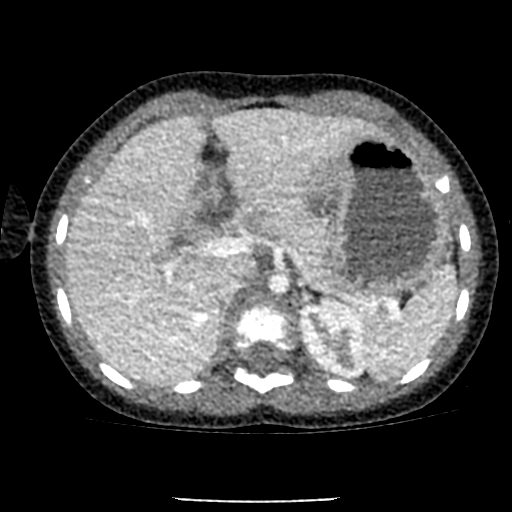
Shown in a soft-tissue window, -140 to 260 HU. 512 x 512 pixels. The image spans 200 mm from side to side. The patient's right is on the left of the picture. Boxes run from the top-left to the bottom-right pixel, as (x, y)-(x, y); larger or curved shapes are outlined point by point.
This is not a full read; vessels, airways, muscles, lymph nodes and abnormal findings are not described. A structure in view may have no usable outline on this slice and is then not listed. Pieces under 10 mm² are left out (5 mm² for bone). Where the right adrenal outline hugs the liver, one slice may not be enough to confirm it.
Transverse CT slice, girl under 2 years old, IV contrast given.
On this slice:
| Structure | Location |
|---|---|
| Liver | outline (252, 108) (282, 108) (345, 116) (374, 124) (379, 131) (375, 135) (358, 137) (320, 172) (306, 206) (260, 203) (247, 205) (239, 212) (237, 221) (253, 235) (253, 268) (239, 288) (231, 287) (224, 294) (218, 314) (215, 353) (197, 377) (169, 385) (155, 385) (130, 377) (96, 351) (74, 311) (65, 279) (66, 242) (72, 220) (108, 163) (139, 129) (167, 118) (218, 116) |
| Right adrenal gland | outline (231, 289) (237, 289) (237, 291) (231, 298) (226, 310) (222, 347) (221, 350) (218, 351) (217, 343) (220, 313) (225, 297) |
| Pancreas | outline (264, 205) (295, 207) (322, 223) (343, 254) (348, 272) (348, 287) (335, 289) (316, 283) (289, 246) (240, 222) (239, 218) (247, 208) |
| Spinal canal | (248, 343)-(280, 373) |
| Left kidney | outline (321, 296) (328, 296) (355, 310) (361, 320) (364, 369) (357, 377) (347, 378) (324, 369) (304, 344) (299, 326) (299, 313) (308, 302) (319, 304) |
| Stomach | outline (372, 136) (395, 139) (418, 161) (441, 205) (446, 225) (445, 247) (432, 272) (419, 285) (386, 297) (370, 296) (350, 284) (348, 262) (335, 232) (337, 197) (332, 195) (323, 201) (310, 198) (323, 171) (356, 141) |
| Spleen | outline (444, 264) (451, 264) (456, 276) (455, 304) (445, 330) (430, 351) (405, 374) (390, 381) (376, 380) (364, 357) (365, 327) (362, 315) (404, 309) (412, 296) |
| Skeleton | (56, 217)-(67, 242); (58, 291)-(70, 320); (102, 364)-(129, 387); (176, 381)-(199, 393); outline (240, 369) (261, 378) (270, 374) (288, 375) (291, 377) (291, 381) (285, 385) (279, 385) (261, 392) (239, 381) (236, 378) (235, 374); (238, 308)-(284, 347); (329, 380)-(351, 391); (403, 360)-(428, 381); (436, 177)-(449, 191); (456, 291)-(467, 317); (460, 227)-(469, 249) |
| Outer skin contour | outline (193, 71) (330, 73) (364, 78) (399, 93) (415, 104) (463, 155) (485, 194) (493, 217) (498, 246) (497, 280) (487, 325) (475, 352) (457, 378) (432, 402) (406, 415) (354, 430) (318, 432) (255, 426) (220, 432) (178, 431) (148, 425) (112, 411) (93, 398) (66, 368) (44, 328) (27, 269) (18, 261) (1, 261) (4, 212) (1, 207) (11, 200) (35, 194) (71, 144) (120, 98) (152, 80) |